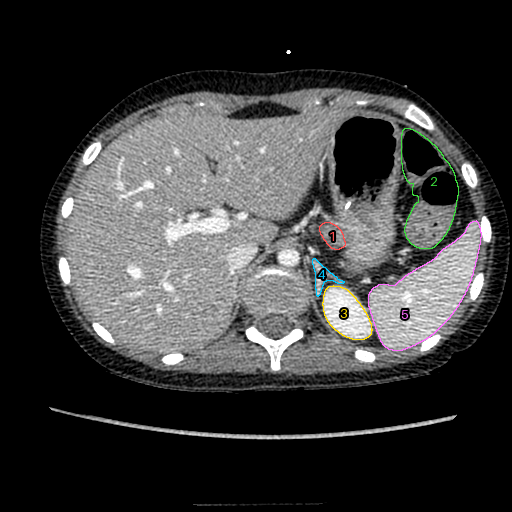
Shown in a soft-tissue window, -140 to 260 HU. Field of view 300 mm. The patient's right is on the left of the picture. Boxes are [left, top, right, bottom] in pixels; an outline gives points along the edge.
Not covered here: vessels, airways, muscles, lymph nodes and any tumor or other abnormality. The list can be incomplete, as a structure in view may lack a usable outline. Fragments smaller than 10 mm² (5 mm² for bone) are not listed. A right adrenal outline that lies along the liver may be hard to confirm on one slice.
Axial CT image, 12-year-old girl, IV and oral contrast given.
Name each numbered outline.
1: pancreas
2: large intestine
3: left kidney
4: left adrenal gland
5: spleen
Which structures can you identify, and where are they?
[{"structure": "liver", "location": ["outline 344,108 355,111 342,117 331,128 313,178 302,198 277,224 277,233 272,240 241,270 229,319 216,340 194,349 148,355 119,341 93,317 70,273 68,235 76,193 97,156 114,138 140,122 165,114 257,119"]},
{"structure": "spinal canal", "location": ["outline 266,314 281,314 287,317 290,320 289,329 281,335 269,335 265,333 259,327 258,322 260,318"]},
{"structure": "left adrenal gland", "location": ["outline 313,258 315,258 338,279 344,282 337,283 332,280 325,281 323,283 320,294 317,296 315,289 315,272 312,264"]},
{"structure": "pancreas", "location": ["outline 324,222 330,222 336,225 341,230 345,241 345,245 343,247 339,249 334,249 326,243 319,231 319,226"]},
{"structure": "left kidney", "location": ["outline 333,285 347,289 360,303 371,323 372,330 368,337 364,339 352,339 342,335 329,324 324,315 322,302 325,289 328,286"]},
{"structure": "stomach", "location": ["outline 351,115 386,118 400,129 395,232 382,264 365,269 349,268 342,257 346,238 334,212 328,174 330,136 334,128"]},
{"structure": "spleen", "location": ["outline 476,220 481,232 477,258 467,290 456,309 433,334 415,345 402,350 385,347 368,306 371,289 378,284 394,285 433,259 458,238 470,222"]},
{"structure": "large intestine", "location": ["outline 404,128 419,132 437,147 452,168 458,186 455,212 449,229 432,248 414,246 404,232 406,220 418,201 418,197 412,194 413,184 406,180 402,170 401,134"]},
{"structure": "skeleton", "location": ["[59, 258, 69, 282]", "[62, 199, 72, 216]", "[84, 143, 99, 163]", "[93, 323, 112, 341]", "[163, 354, 181, 364]", "outline 249,328 254,328 265,337 273,340 279,340 295,329 300,330 302,332 302,335 300,338 292,342 282,352 279,359 279,367 277,369 274,369 271,366 271,359 268,351 261,344 251,340 247,336 246,331", "[356, 350, 373, 361]", "outline 411,105 418,108 429,118 432,124 431,128 424,127 407,117 406,111", "[421, 335, 439, 350]", "[462, 164, 476, 186]", "[470, 275, 483, 298]", "[481, 218, 491, 240]"]},
{"structure": "outer skin contour", "location": ["outline 304,68 372,74 406,86 426,100 481,159 510,215 510,276 487,326 468,347 434,371 409,379 358,387 207,393 155,387 107,371 76,342 62,322 42,270 42,214 62,167 80,141 109,110 135,90 155,80 192,70 280,73"]}]